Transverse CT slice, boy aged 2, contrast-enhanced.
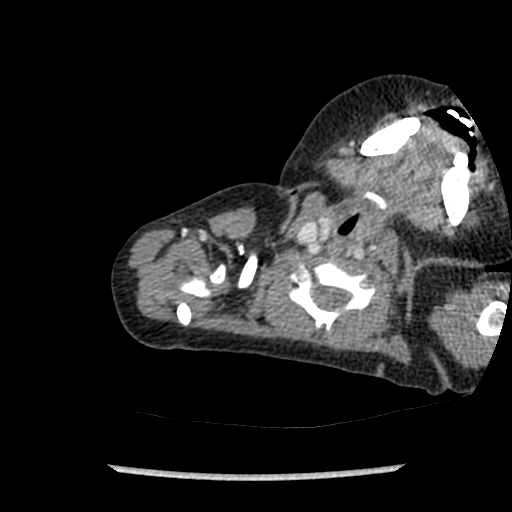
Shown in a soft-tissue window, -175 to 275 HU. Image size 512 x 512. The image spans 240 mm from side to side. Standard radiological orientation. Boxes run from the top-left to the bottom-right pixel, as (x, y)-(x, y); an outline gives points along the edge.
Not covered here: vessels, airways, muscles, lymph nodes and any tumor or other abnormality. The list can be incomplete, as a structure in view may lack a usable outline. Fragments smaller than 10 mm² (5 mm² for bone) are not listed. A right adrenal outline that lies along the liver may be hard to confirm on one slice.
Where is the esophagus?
At (325, 238)-(344, 256).
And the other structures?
Vertebral canal: outline (327, 286) (339, 288) (343, 292) (345, 299) (341, 307) (336, 309) (323, 309) (316, 304) (314, 300) (314, 295) (316, 291) (322, 287)
Bone: (177, 303)-(191, 324); (182, 279)-(209, 296); (210, 265)-(225, 283); (238, 256)-(256, 287); outline (304, 271) (308, 274) (310, 297) (315, 305) (321, 310) (327, 312) (331, 311) (337, 314) (332, 321) (329, 329) (326, 328) (326, 325) (324, 323) (317, 327) (315, 324) (316, 320) (300, 304) (291, 299) (289, 296) (292, 291) (297, 290) (300, 286) (298, 282) (294, 280) (291, 276) (294, 274) (296, 277) (299, 277) (304, 273); outline (327, 263) (331, 263) (339, 270) (351, 277) (361, 275) (364, 276) (360, 283) (365, 285) (361, 285) (360, 287) (364, 289) (373, 288) (374, 290) (366, 306) (360, 309) (348, 309) (346, 307) (353, 297) (351, 292) (341, 287) (334, 285) (325, 285) (320, 282) (320, 279) (315, 269) (319, 265); outline (406, 117) (418, 118) (420, 128) (418, 132) (410, 135) (408, 137) (410, 140) (406, 142) (394, 154) (367, 156) (360, 151) (362, 144) (378, 130) (390, 125) (394, 121) (401, 120); (365, 192)-(385, 208); outline (448, 144) (450, 148) (456, 148) (466, 157) (466, 167) (470, 173) (468, 182) (466, 184) (469, 190) (467, 210) (460, 221) (455, 225) (449, 221) (441, 192) (441, 183) (445, 175) (443, 171) (448, 170) (453, 166) (453, 160) (456, 155) (447, 148); (448, 110)-(471, 126); outline (494, 301) (502, 302) (505, 305) (504, 313) (502, 315) (503, 318) (501, 325) (498, 329) (498, 333) (492, 336) (485, 336) (480, 332) (476, 324) (480, 318) (481, 313) (490, 304) (490, 302)
Body surface (skin): outline (389, 74) (411, 75) (447, 85) (481, 133) (510, 209) (511, 260) (485, 268) (487, 271) (510, 272) (510, 304) (493, 350) (475, 384) (459, 393) (429, 393) (375, 377) (298, 361) (243, 353) (161, 349) (132, 336) (118, 315) (111, 286) (113, 266) (126, 241) (149, 222) (210, 194) (238, 184) (272, 179) (280, 172) (311, 121) (330, 100) (360, 82)